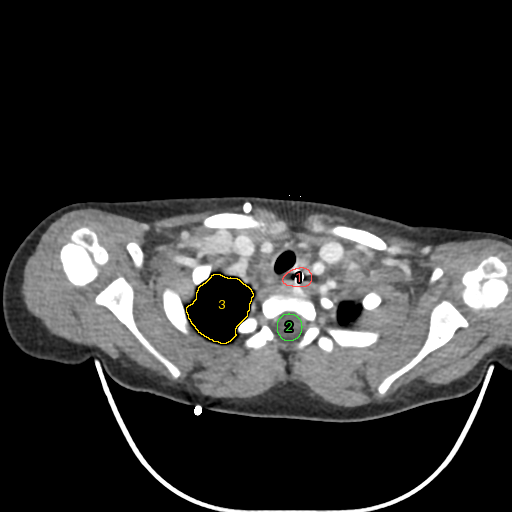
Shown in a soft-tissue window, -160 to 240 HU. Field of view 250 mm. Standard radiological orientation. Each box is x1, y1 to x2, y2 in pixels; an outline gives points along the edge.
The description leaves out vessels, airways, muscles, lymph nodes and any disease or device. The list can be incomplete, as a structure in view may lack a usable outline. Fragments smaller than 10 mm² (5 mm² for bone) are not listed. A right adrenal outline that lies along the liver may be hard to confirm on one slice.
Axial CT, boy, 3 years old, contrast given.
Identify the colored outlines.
1: esophagus
2: spinal canal
3: right lung
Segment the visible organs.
[{"structure": "right lung", "location": ["outline [213, 274, 237, 278, 253, 293, 247, 316, 236, 327, 236, 335, 226, 343, 213, 341, 198, 332, 186, 312, 186, 307, 196, 298, 198, 287]"]},
{"structure": "spinal canal", "location": ["x1=277 y1=313 x2=302 y2=340"]},
{"structure": "esophagus", "location": ["x1=282 y1=267 x2=311 y2=286"]},
{"structure": "skeleton", "location": ["x1=61 y1=228 x2=107 y2=285", "outline [119, 278, 123, 279, 131, 288, 133, 295, 131, 313, 137, 330, 153, 349, 177, 369, 177, 375, 174, 375, 168, 367, 153, 354, 109, 308, 97, 302, 97, 296, 111, 283]", "x1=128 y1=243 x2=142 y2=265", "x1=164 y1=291 x2=186 y2=332", "x1=192 y1=266 x2=210 y2=283", "x1=205 y1=214 x2=256 y2=228", "x1=240 y1=319 x2=255 y2=331", "x1=248 y1=327 x2=272 y2=347", "x1=262 y1=296 x2=315 y2=319", "x1=302 y1=328 x2=317 y2=345", "x1=319 y1=338 x2=331 y2=350", "x1=322 y1=299 x2=331 y2=307", "x1=331 y1=330 x2=376 y2=346", "outline [338, 227, 346, 227, 368, 232, 379, 238, 383, 242, 384, 247, 382, 249, 377, 249, 338, 235, 334, 231]", "x1=363 y1=293 x2=379 y2=309", "outline [443, 302, 447, 302, 453, 306, 463, 317, 466, 324, 458, 327, 445, 343, 427, 353, 413, 366, 395, 378, 383, 392, 380, 391, 381, 384, 388, 377, 409, 364, 420, 352, 428, 338, 432, 313, 434, 309]", "x1=431 y1=269 x2=441 y2=281", "x1=463 y1=257 x2=507 y2=307"]},
{"structure": "outer skin contour", "location": ["outline [206, 196, 257, 196, 321, 202, 407, 224, 509, 236, 510, 369, 499, 363, 491, 364, 482, 373, 474, 392, 460, 399, 437, 401, 365, 421, 310, 421, 204, 411, 198, 404, 179, 403, 125, 389, 111, 380, 106, 369, 94, 360, 81, 363, 49, 361, 23, 351, 14, 342, 1, 323, 1, 275, 24, 239, 45, 218, 65, 206, 82, 202, 120, 203]"]}]